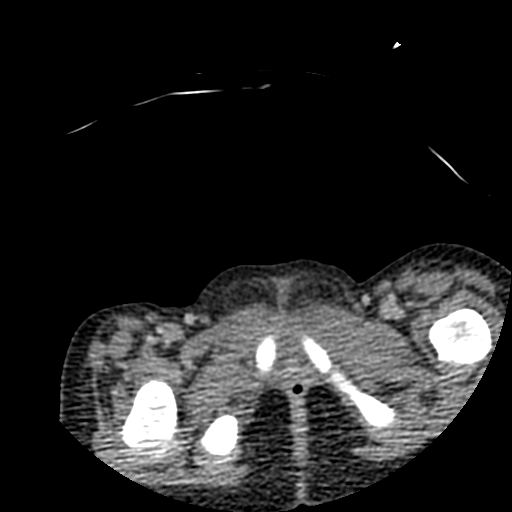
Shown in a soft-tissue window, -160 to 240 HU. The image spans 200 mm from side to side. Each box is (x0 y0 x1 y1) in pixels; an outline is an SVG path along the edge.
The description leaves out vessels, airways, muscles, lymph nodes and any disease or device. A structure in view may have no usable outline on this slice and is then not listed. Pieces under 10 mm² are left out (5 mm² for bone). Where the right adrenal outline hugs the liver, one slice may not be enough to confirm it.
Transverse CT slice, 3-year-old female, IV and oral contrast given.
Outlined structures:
[{"structure": "rectum", "location": ["(285 374 307 411)"]},
{"structure": "right proximal femur", "location": ["outline M151 381H160L170 387L176 407L175 429L166 450L160 455L133 449L122 439V429L132 410L136 394L143 385Z"]},
{"structure": "left proximal femur", "location": ["outline M461 309L472 310L483 318L491 340L487 354L480 360L467 364L451 363L438 359V352L429 334L430 328L437 321Z"]},
{"structure": "other bones", "location": ["(201 415 237 455)", "(256 337 275 370)", "(304 339 330 371)", "outline M333 371H336L342 375L360 393L366 394L390 408L394 414L393 419L387 425L379 427L371 424L364 417L350 395L347 392L341 390L336 385L335 381L329 379Z"]},
{"structure": "skin surface", "location": ["outline M430 244L466 246L509 268L506 305H510V309L479 380L453 418L418 453L364 487L313 507L298 505L291 510L199 509L151 489L103 461L68 428L62 417L60 378L66 351L78 327L105 308L132 302L179 304L195 296L222 272L246 264L315 260L351 274H370L404 254Z"]}]